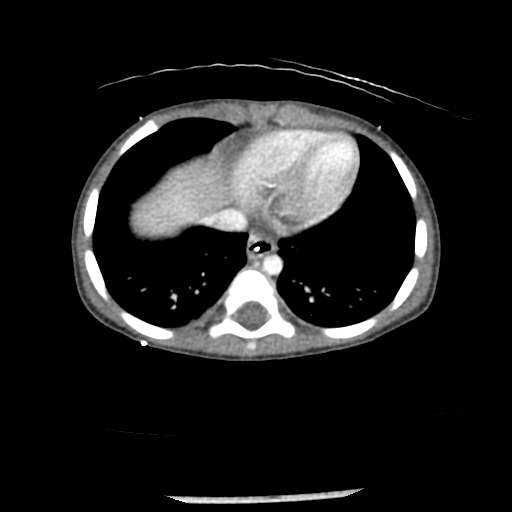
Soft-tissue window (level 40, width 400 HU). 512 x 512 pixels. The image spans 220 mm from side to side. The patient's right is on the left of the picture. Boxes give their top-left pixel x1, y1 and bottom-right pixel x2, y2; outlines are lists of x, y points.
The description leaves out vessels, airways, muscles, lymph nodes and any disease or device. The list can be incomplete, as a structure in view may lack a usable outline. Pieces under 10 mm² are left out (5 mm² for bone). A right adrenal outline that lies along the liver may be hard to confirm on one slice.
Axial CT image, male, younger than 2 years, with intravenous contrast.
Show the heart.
Outline [280, 127, 344, 131, 354, 140, 358, 152, 355, 179, 341, 205, 328, 217, 284, 235, 273, 233, 241, 211, 232, 200, 228, 179, 232, 159, 246, 141, 258, 132]; 20.3 cm².
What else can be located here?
- Spinal canal: x1=235 y1=301 x2=267 y2=329
- Right lung: outline [192, 118, 221, 122, 230, 130, 208, 148, 169, 164, 137, 193, 126, 206, 126, 231, 135, 243, 142, 246, 166, 244, 199, 228, 243, 236, 245, 260, 219, 296, 196, 315, 177, 324, 154, 323, 125, 308, 106, 284, 94, 250, 98, 202, 115, 165, 133, 146, 167, 124]; 29.4 cm²
- Left lung: outline [359, 137, 371, 141, 390, 159, 407, 190, 415, 220, 412, 261, 395, 294, 382, 308, 359, 321, 341, 325, 319, 324, 294, 312, 278, 290, 278, 279, 284, 268, 280, 245, 284, 240, 300, 238, 325, 226, 340, 212, 358, 177, 361, 161]; 28.2 cm²
- Esophagus: x1=247 y1=228 x2=275 y2=259; 1.3 cm²
- Liver: outline [211, 154, 219, 154, 223, 160, 229, 203, 171, 235, 137, 235, 131, 225, 131, 215, 136, 203, 174, 167]; 9.6 cm²
- Bones: x1=84 y1=190 x2=97 y2=235; x1=85 y1=251 x2=105 y2=297; outline [150, 121, 154, 123, 156, 129, 136, 141, 121, 153, 121, 149, 126, 141, 135, 132]; x1=122 y1=313 x2=171 y2=339; outline [246, 270, 258, 272, 272, 287, 272, 294, 276, 300, 277, 311, 280, 317, 293, 328, 291, 336, 286, 337, 279, 333, 269, 333, 259, 337, 242, 337, 232, 333, 211, 335, 211, 329, 227, 317, 250, 332, 259, 329, 271, 318, 268, 310, 260, 302, 252, 299, 245, 301, 228, 315, 225, 303, 229, 290, 238, 275]; x1=325 y1=319 x2=374 y2=338; outline [393, 153, 401, 160, 413, 180, 415, 186, 414, 196, 409, 191, 392, 158, 391, 155]; x1=392 y1=269 x2=417 y2=308; x1=415 y1=220 x2=426 y2=256
- Skin surface: outline [228, 98, 297, 100, 342, 110, 372, 126, 411, 163, 427, 189, 439, 232, 439, 269, 435, 289, 427, 306, 416, 317, 382, 335, 342, 349, 287, 359, 226, 361, 148, 345, 109, 327, 86, 306, 74, 273, 72, 230, 78, 203, 96, 167, 110, 149, 145, 118, 180, 106]